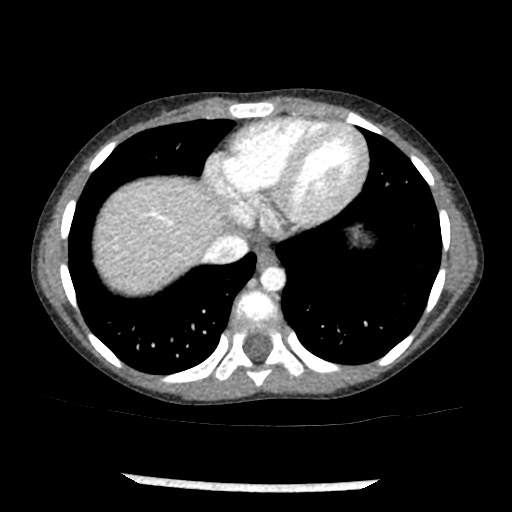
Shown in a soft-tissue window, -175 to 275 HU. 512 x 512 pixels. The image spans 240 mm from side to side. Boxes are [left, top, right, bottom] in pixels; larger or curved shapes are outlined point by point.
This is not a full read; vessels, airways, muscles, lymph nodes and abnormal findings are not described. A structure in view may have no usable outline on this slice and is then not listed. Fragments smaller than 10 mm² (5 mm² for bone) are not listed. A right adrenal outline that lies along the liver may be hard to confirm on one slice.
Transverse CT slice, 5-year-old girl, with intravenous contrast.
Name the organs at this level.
Right lung, liver, heart, spinal canal, esophagus and left lung.
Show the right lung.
Outline 195,120 230,120 233,124 210,151 197,173 148,173 128,179 112,190 93,217 89,236 91,266 106,292 114,298 129,301 158,296 201,266 233,264 250,253 255,256 255,266 231,301 227,321 215,348 200,362 185,369 150,373 123,361 86,322 70,274 70,229 76,206 90,177 123,142 145,130; 41.7 cm².
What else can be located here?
Liver: outline 156,176 202,180 234,230 215,237 197,263 163,287 137,295 121,293 105,283 94,263 96,223 104,205 116,191 136,180; [350, 225, 369, 245]; 26.6 cm²
Heart: outline 274,117 302,117 346,124 359,132 368,152 365,176 353,197 327,219 281,239 263,237 231,221 213,198 204,178 207,158 224,140 247,124; 33.6 cm²
Spinal canal: [243, 333, 271, 359]
Esophagus: [258, 251, 277, 272]
Left lung: outline 362,130 391,142 409,159 427,184 439,219 441,255 425,307 410,332 380,357 366,363 347,364 329,361 308,350 285,319 281,302 287,275 276,249 280,243 316,230 337,218 362,191 370,168 370,153 with a hole 356,220 362,221 378,236 373,248 350,250 345,245 341,230; 50.6 cm²
Bones: [60, 264, 75, 306]; [61, 200, 75, 238]; [89, 142, 114, 170]; outline 90,334 97,338 115,356 120,363 119,367 108,361 92,345 89,338; outline 222,335 224,335 227,338 227,349 215,367 207,376 198,380 187,382 167,382 163,380 168,376 192,368 207,359 218,346; outline 244,331 245,335 242,340 241,347 243,352 251,362 251,365 238,365 225,379 221,380 216,377 216,370 230,352 233,345 234,335 236,333 241,333; [230, 103, 273, 117]; [237, 291, 275, 321]; [247, 370, 270, 385]; outline 273,332 276,332 281,336 281,340 285,348 301,365 303,371 298,375 290,373 289,370 281,362 271,364 266,363 266,360 273,348 273,341 271,335 271,333; outline 292,332 294,333 299,343 308,352 326,362 335,365 338,368 330,372 318,372 310,368 292,349 289,344 287,339; [346, 112, 380, 133]; outline 409,336 412,337 409,345 393,361 385,365 381,365 379,363 395,346; [412, 156, 434, 185]; [427, 269, 445, 311]; [440, 210, 450, 249]
Skin surface: outline 289,88 333,90 374,102 411,125 434,148 465,194 481,239 483,267 470,300 447,331 418,357 383,381 343,397 183,405 151,397 114,379 84,358 64,338 42,304 33,282 31,256 35,231 61,176 95,135 144,103 198,92 256,92